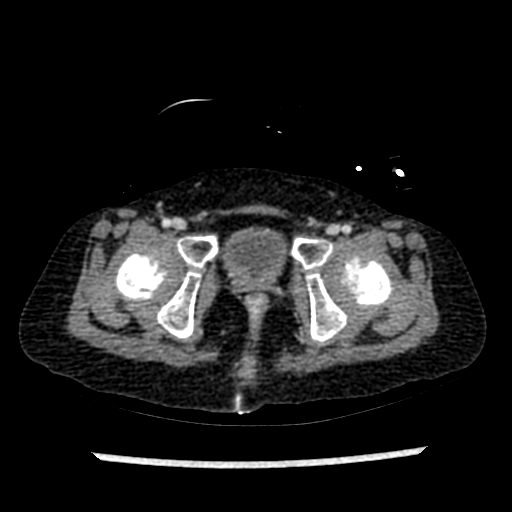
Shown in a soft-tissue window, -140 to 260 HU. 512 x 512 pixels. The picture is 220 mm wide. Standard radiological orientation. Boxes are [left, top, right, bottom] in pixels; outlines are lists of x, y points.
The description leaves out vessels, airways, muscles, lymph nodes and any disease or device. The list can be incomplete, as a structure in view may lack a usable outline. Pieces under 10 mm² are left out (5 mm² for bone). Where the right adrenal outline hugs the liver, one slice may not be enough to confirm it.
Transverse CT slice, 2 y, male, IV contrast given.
On this slice:
- Right femoral head: [116, 253, 165, 298]
- Urinary bladder: outline 260,226 274,228 285,237 286,255 281,274 271,283 235,284 228,278 222,260 225,241 233,232
- Rectum: [244, 292, 269, 314]
- Left femoral head: [340, 255, 390, 304]
- Other bones: outline 188,272 199,274 202,280 202,286 195,292 192,332 187,337 182,338 171,333 158,321 157,316 162,307 181,287; [177, 236, 217, 267]; [292, 238, 332, 269]; outline 311,274 319,275 330,299 346,316 345,324 331,337 323,341 314,339 310,333 311,307 306,287 306,277
- Skin surface: outline 226,167 266,168 324,178 443,234 461,256 484,312 485,337 474,360 449,375 370,397 283,405 226,415 159,407 94,391 47,370 26,353 19,334 24,305 57,243 75,222 96,210 127,202 200,172